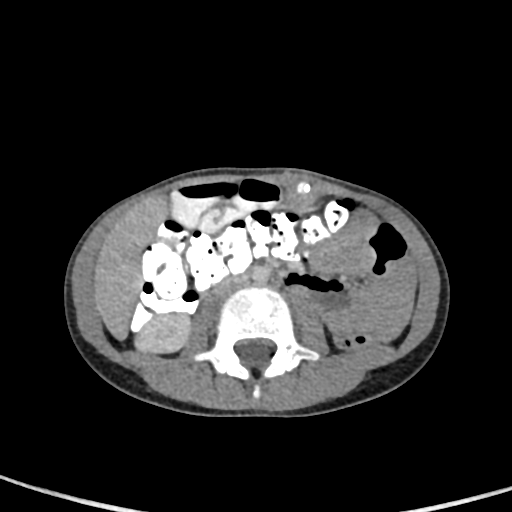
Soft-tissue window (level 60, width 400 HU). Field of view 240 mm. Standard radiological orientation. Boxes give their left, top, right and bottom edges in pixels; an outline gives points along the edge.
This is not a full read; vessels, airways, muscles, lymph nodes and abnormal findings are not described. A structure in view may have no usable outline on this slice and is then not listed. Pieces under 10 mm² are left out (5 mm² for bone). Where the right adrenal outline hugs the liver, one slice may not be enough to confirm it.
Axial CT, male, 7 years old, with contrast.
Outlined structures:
Liver: outline (155, 196) (165, 196) (167, 206) (142, 250) (139, 289) (127, 332) (122, 339) (118, 339) (108, 328) (96, 302) (94, 280) (98, 256) (106, 237) (117, 222) (131, 208). The large intestine is at outline (339, 197) (352, 199) (353, 210) (339, 229) (307, 249) (306, 264) (274, 256) (254, 259) (244, 271) (228, 275) (208, 287) (192, 313) (184, 310) (163, 312) (137, 331) (131, 331) (142, 287) (143, 252) (164, 220) (174, 220) (190, 232) (200, 230) (215, 237) (227, 224) (255, 209) (284, 210) (304, 215) (319, 212) (329, 201); left=334, top=333, right=379, bottom=350. Right kidney: left=135, top=312, right=190, bottom=353. The small intestine is at outline (248, 177) (280, 186) (283, 191) (282, 201) (271, 209) (252, 208) (242, 216) (228, 221) (214, 235) (199, 228) (189, 229) (171, 214) (170, 194) (176, 188) (202, 182) (236, 181); outline (358, 207) (364, 207) (391, 223) (407, 242) (415, 264) (416, 286) (411, 313) (399, 334) (387, 343) (366, 331) (331, 332) (305, 299) (283, 287) (278, 274) (281, 269) (309, 271) (310, 248) (344, 227). The stomach is at left=285, top=182, right=318, bottom=208. The bones are at outline (247, 288) (267, 288) (280, 296) (287, 307) (296, 343) (316, 353) (316, 359) (302, 357) (290, 370) (268, 377) (265, 371) (272, 362) (277, 345) (267, 337) (242, 338) (234, 343) (233, 351) (248, 373) (245, 379) (219, 372) (210, 359) (196, 359) (197, 355) (215, 347) (224, 305) (238, 291); left=254, top=387, right=259, bottom=397. Skin surface: outline (272, 168) (310, 170) (373, 190) (402, 206) (423, 226) (439, 251) (449, 284) (445, 326) (426, 363) (407, 381) (379, 397) (343, 409) (299, 417) (214, 417) (182, 413) (137, 399) (100, 377) (78, 351) (68, 329) (64, 308) (68, 262) (89, 225) (122, 199) (175, 176) (215, 169) (255, 171).